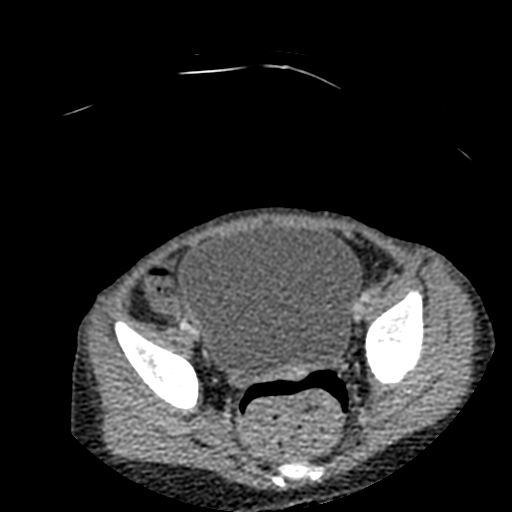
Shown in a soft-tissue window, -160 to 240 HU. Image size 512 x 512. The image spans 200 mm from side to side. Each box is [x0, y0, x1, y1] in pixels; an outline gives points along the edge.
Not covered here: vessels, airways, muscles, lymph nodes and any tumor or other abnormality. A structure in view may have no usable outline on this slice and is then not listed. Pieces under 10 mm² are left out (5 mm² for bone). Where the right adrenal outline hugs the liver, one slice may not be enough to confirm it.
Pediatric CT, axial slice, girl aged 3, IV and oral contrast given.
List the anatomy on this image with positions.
Large bowel: [141, 264, 181, 315]. The bladder is at outline 271,224 305,225 326,230 354,252 359,261 361,279 349,338 343,353 331,361 291,373 235,378 219,369 192,323 178,283 178,273 184,258 200,243 240,228. The rectum is at outline 327,365 343,366 353,383 354,415 345,443 332,454 312,461 281,462 250,455 235,429 234,398 238,390 253,382. The bone is at outline 118,322 123,322 154,345 183,358 192,367 198,387 196,402 191,408 184,409 172,405 160,397 143,380 127,358 119,342 116,333; [274, 478, 282, 484]; [281, 465, 306, 477]; [310, 472, 320, 479]; outline 410,292 417,292 421,298 423,331 419,357 399,381 383,383 375,376 368,362 366,337 371,325. Body surface (skin): outline 266,206 343,214 438,252 456,266 477,291 489,317 493,343 483,372 453,418 418,453 376,481 308,510 295,510 294,507 278,511 232,511 210,507 209,510 200,510 191,503 131,479 103,461 79,439 70,415 76,340 80,325 98,295 161,244 222,214.